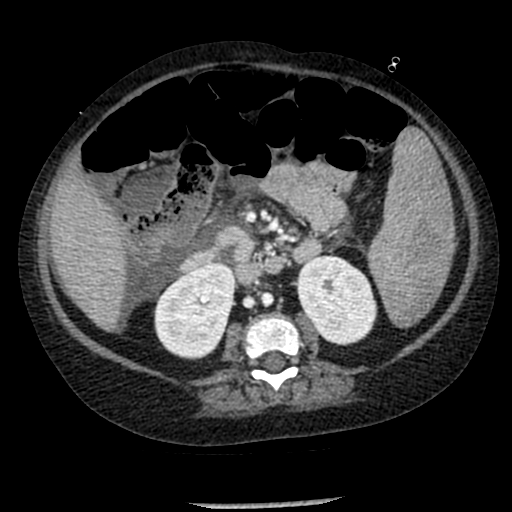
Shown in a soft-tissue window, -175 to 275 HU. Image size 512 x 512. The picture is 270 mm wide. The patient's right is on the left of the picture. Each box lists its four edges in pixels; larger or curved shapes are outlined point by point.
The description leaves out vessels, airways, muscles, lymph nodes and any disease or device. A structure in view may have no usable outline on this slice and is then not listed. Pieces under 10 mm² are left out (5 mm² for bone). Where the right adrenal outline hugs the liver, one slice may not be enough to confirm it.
CT, axial slice, 2 y, male, with intravenous contrast.
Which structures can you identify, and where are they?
[{"structure": "liver", "location": ["outline (72, 162) (77, 176) (108, 211) (124, 241) (121, 308) (117, 324) (110, 331) (99, 326) (73, 301) (58, 277) (53, 260) (49, 238) (52, 203) (62, 173)"]},
{"structure": "large intestine", "location": ["outline (176, 75) (188, 81) (186, 130) (209, 151) (218, 171) (209, 207) (192, 240) (181, 247) (164, 244) (160, 250) (161, 260) (153, 267) (142, 268) (130, 258) (128, 236) (118, 214) (122, 209) (154, 213) (173, 181) (176, 157) (149, 156) (127, 171) (114, 193) (101, 197) (80, 178) (76, 170) (77, 150) (89, 132) (113, 109) (146, 88)", "outline (252, 70) (293, 74) (297, 76) (299, 79) (294, 87) (289, 91) (278, 96) (269, 98) (266, 95) (266, 91) (254, 79) (251, 72)", "outline (355, 86) (371, 90) (406, 111) (408, 122) (397, 133) (393, 144) (388, 149) (372, 152) (363, 140) (351, 135) (345, 129) (347, 92)"]},
{"structure": "right kidney", "location": ["outline (211, 263) (226, 265) (234, 276) (233, 298) (225, 328) (219, 342) (207, 355) (194, 359) (179, 357) (169, 352) (156, 334) (156, 305) (162, 293) (176, 280)"]},
{"structure": "duodenum", "location": ["outline (231, 225) (236, 225) (244, 229) (253, 240) (254, 250) (248, 261) (244, 263) (235, 261) (233, 258) (234, 245) (230, 244) (217, 252) (211, 261) (202, 263) (183, 273) (180, 270) (181, 263) (188, 256) (197, 250) (207, 250) (210, 248) (215, 241) (215, 234) (219, 230)"]},
{"structure": "small intestine", "location": ["outline (241, 68) (249, 68) (251, 77) (268, 100) (289, 93) (306, 76) (326, 77) (341, 83) (345, 89) (343, 130) (362, 141) (367, 151) (366, 163) (344, 199) (349, 208) (348, 216) (316, 238) (322, 246) (321, 253) (302, 264) (290, 258) (279, 272) (262, 272) (246, 286) (236, 278) (234, 269) (237, 265) (250, 262) (261, 265) (270, 257) (288, 257) (309, 233) (311, 226) (302, 215) (275, 198) (233, 183) (226, 173) (230, 167) (219, 164) (210, 149) (188, 130) (186, 109) (191, 77) (207, 69)"]},
{"structure": "left kidney", "location": ["outline (321, 255) (347, 260) (364, 275) (371, 289) (376, 307) (375, 318) (365, 336) (353, 343) (343, 345) (326, 339) (298, 298) (297, 280) (302, 266)"]},
{"structure": "spleen", "location": ["outline (408, 126) (418, 128) (425, 135) (439, 160) (451, 201) (455, 243) (447, 277) (434, 304) (412, 325) (398, 327) (390, 319) (378, 291) (368, 265) (367, 252) (384, 220) (386, 192) (393, 171) (394, 144) (399, 133)"]},
{"structure": "bones", "location": ["outline (271, 318) (279, 320) (282, 319) (292, 325) (297, 333) (297, 351) (295, 354) (289, 354) (276, 348) (268, 349) (252, 358) (247, 353) (247, 347) (251, 345) (247, 340) (248, 332) (255, 324) (262, 320) (268, 320)", "outline (290, 367) (295, 367) (297, 369) (296, 374) (292, 377) (286, 378) (277, 389) (275, 389) (270, 383) (264, 379) (256, 379) (252, 375) (252, 372) (254, 370) (262, 370) (268, 374) (279, 374)"]},
{"structure": "skin surface", "location": ["outline (218, 41) (254, 41) (296, 52) (327, 52) (377, 68) (423, 101) (456, 136) (477, 167) (491, 200) (497, 228) (499, 268) (493, 306) (479, 344) (465, 368) (445, 389) (415, 409) (375, 425) (331, 434) (225, 447) (174, 445) (132, 433) (96, 413) (70, 388) (44, 350) (24, 303) (18, 271) (21, 221) (42, 166) (77, 117) (121, 78) (174, 50)"]}]